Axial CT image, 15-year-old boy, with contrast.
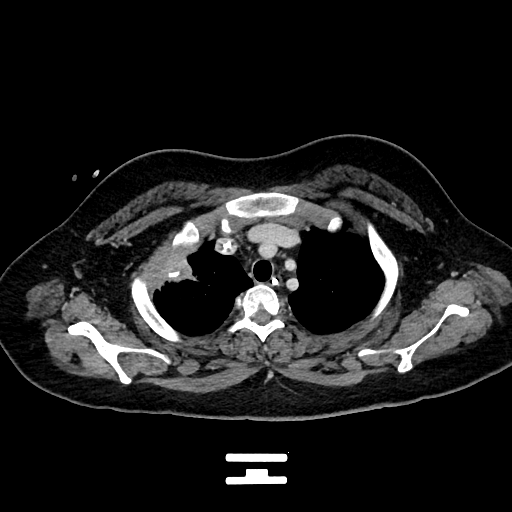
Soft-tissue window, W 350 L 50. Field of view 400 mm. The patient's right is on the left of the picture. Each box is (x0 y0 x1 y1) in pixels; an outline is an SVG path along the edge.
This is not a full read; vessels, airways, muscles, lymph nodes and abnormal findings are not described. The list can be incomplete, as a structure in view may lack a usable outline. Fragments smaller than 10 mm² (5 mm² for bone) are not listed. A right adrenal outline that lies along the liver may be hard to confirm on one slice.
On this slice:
The vertebral canal is at outline M260 309L265 310L269 314L268 321L263 325L257 324L253 318L256 311Z. The right lung is at outline M208 242L213 244V250L218 254L234 258L252 284L234 297L227 316L214 329L205 333H184L162 316L154 302V295L157 291L161 293L167 284L178 285L188 280L200 284L202 281L194 271L190 259Z. The left lung is at outline M313 230H320L331 237L342 234L356 236L367 247L383 275V285L373 306L364 316L337 331L317 333L309 329L294 314L288 300L300 286L298 257L305 236Z. The esophagus is at (268 274 282 288). Bone at outline M82 321L87 322L93 326L108 343L136 350L150 349L161 354L168 360L165 361L160 357L144 351H120L116 356L117 363L122 371L130 379L128 383H124L120 380V377L114 367L99 353L94 343L87 336L81 334L74 335L68 331V328L70 326Z; outline M137 279L145 285L148 297L154 309L174 332L177 338L175 340L167 339L157 333L147 323L139 312L132 295V286Z; outline M190 222L197 230V239L192 242H181L175 244L173 242L175 237L178 234H180L187 224Z; (222 220 229 231); outline M262 193L283 194L297 199V202L293 211L289 213L254 215L252 217H247L245 215L240 216L234 213H230L226 207L227 203L238 198Z; outline M259 285L267 286L275 293L279 306L277 312L275 314H272L264 307V305L260 301L257 304V309L248 318L259 326H264L277 319L283 323L282 327H277L272 330L264 340H261L255 332L246 327L237 328L231 331V328L245 317L244 307L242 304L247 292Z; (329 218 339 228); (359 349 374 355); outline M370 226L390 252L397 266V276L393 291L386 304L377 314L376 312L387 287V277L372 251L369 235Z; outline M450 304H455L467 308V315L461 316L456 313H451L446 316L440 323L438 328L414 349L410 358L411 367L404 371H399L398 366L402 360V356L396 352V350L409 347L427 335L439 322L446 308Z. Body surface (skin): outline M341 134L372 136L403 148L429 170L470 221L511 245L510 367L463 389L404 405L317 419L260 421L133 413L80 405L34 385L1 350V272L63 222L104 175L137 156L155 150L184 149L233 158H254L278 154L320 138Z.